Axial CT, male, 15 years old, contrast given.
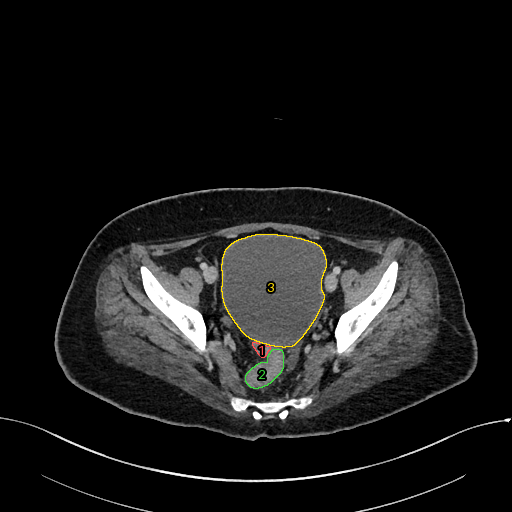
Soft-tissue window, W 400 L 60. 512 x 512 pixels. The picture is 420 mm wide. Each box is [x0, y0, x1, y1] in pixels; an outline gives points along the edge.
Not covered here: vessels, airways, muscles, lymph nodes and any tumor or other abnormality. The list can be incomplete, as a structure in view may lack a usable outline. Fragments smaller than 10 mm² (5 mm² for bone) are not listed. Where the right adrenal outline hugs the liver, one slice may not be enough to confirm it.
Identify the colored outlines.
1: large bowel
2: rectum
3: bladder
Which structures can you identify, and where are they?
- Bladder: outline 255,234 308,240 319,245 325,255 326,267 321,279 322,305 309,328 292,346 274,346 249,338 234,322 223,302 221,264 224,251 234,241
- Rectum: [245, 349, 283, 388]
- Large bowel: [252, 342, 270, 357]
- Bone: outline 142,266 146,267 151,272 171,296 201,314 205,325 205,346 203,350 200,350 148,297 143,286 140,271; outline 303,398 310,399 310,402 303,407 300,408 295,407 291,404 287,404 276,411 265,411 253,404 249,404 244,409 237,410 232,405 232,402 235,399 239,399 246,402 250,401 255,404 263,404 271,402 284,403 290,400 297,401; [253, 411, 261, 419]; [279, 410, 288, 418]; outline 393,261 397,263 397,274 390,298 348,350 340,353 338,352 335,330 340,317 363,301 375,289
- Body surface (skin): outline 285,186 322,188 375,200 418,222 439,241 455,273 465,315 477,345 475,368 464,381 392,415 350,429 313,437 240,439 201,427 173,425 129,413 87,393 67,378 54,348 56,324 82,255 106,224 127,210 177,194 213,188 268,189